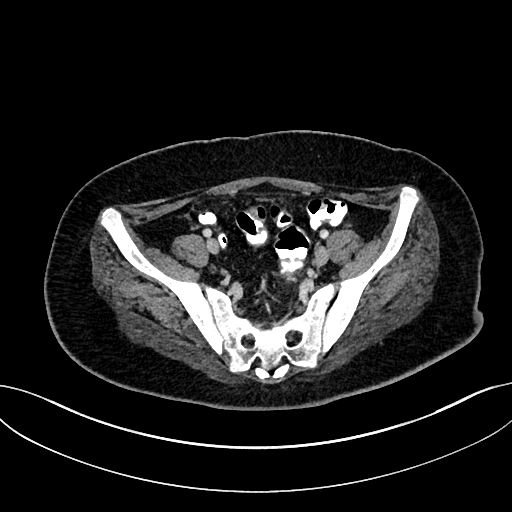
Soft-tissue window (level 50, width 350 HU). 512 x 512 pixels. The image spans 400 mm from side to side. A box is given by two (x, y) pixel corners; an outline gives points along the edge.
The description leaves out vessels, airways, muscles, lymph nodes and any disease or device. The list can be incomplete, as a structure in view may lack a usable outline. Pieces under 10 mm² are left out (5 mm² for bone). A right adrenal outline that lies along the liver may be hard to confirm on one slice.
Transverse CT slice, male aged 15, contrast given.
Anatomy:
Large intestine: outline (202, 212) (211, 212) (216, 217) (224, 235) (227, 238) (227, 245) (223, 249) (220, 247) (218, 238) (213, 229) (207, 223) (201, 223) (198, 220) (198, 215); outline (273, 203) (279, 204) (292, 214) (295, 223) (305, 231) (311, 245) (301, 271) (290, 280) (284, 280) (280, 276) (274, 248) (278, 228) (271, 219) (267, 216) (264, 221) (269, 233) (265, 243) (261, 247) (255, 248) (248, 244) (234, 221) (235, 214) (248, 206) (255, 204) (269, 206); (306, 197)-(347, 231). Skeleton: outline (110, 208) (119, 214) (131, 240) (155, 268) (172, 279) (199, 286) (216, 329) (218, 325) (207, 288) (225, 294) (236, 317) (260, 331) (270, 331) (301, 316) (312, 296) (330, 284) (333, 292) (325, 303) (319, 333) (321, 344) (315, 365) (296, 365) (283, 354) (270, 363) (264, 363) (256, 356) (246, 370) (233, 371) (226, 341) (222, 341) (221, 353) (218, 353) (175, 293) (164, 283) (139, 270) (124, 256) (102, 223) (104, 212) with a hole (289, 329) (297, 329) (303, 334) (300, 343) (289, 349) (284, 337) with a hole (249, 332) (256, 340) (256, 350) (246, 349) (240, 344) (241, 336); (255, 368)-(268, 378); (273, 365)-(288, 378); outline (406, 187) (415, 191) (417, 200) (403, 241) (395, 255) (368, 281) (344, 330) (331, 346) (324, 351) (324, 326) (328, 314) (338, 297) (341, 283) (367, 271) (381, 255) (392, 234) (399, 211) (400, 197). The outer skin contour is at outline (286, 130) (345, 134) (410, 150) (438, 165) (456, 181) (471, 204) (483, 246) (479, 290) (482, 322) (477, 334) (453, 353) (395, 383) (318, 407) (288, 411) (230, 411) (164, 399) (119, 387) (74, 361) (62, 348) (50, 326) (44, 300) (44, 278) (56, 229) (76, 193) (105, 170) (159, 148) (195, 140).